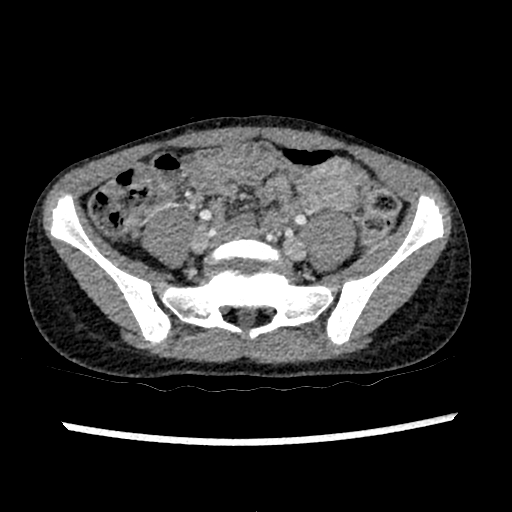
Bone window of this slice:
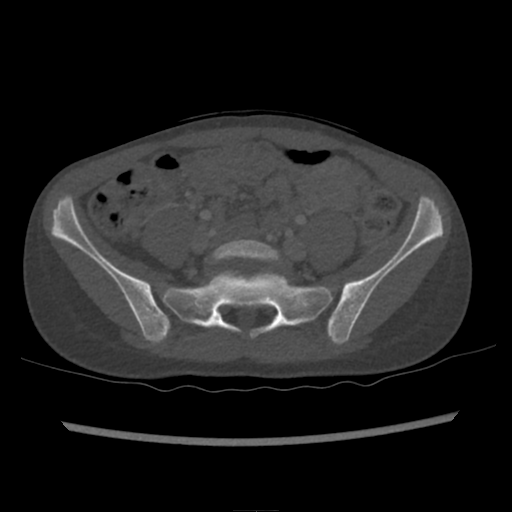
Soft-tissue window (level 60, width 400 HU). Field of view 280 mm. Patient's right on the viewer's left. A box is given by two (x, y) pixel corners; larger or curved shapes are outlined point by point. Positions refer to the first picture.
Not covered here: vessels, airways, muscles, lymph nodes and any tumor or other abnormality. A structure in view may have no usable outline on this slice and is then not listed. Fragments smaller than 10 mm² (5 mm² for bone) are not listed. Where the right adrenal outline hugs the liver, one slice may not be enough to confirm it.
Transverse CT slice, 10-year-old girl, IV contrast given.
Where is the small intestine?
Outline (257, 139) (287, 148) (332, 148) (363, 167) (371, 179) (359, 191) (359, 204) (347, 213) (336, 209) (320, 209) (312, 214) (297, 213) (280, 228) (220, 238) (215, 232) (214, 213) (206, 196) (191, 186) (181, 157) (229, 142).
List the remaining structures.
Large intestine: outline (164, 151) (173, 153) (179, 159) (184, 177) (179, 188) (123, 237) (110, 238) (101, 234) (88, 213) (87, 202) (92, 194) (128, 166) (137, 162) (146, 164) (156, 153); (351, 180)-(403, 248)
Bones: outline (66, 195) (71, 196) (78, 221) (95, 248) (118, 269) (150, 285) (157, 306) (169, 320) (169, 329) (163, 339) (158, 342) (146, 339) (114, 279) (79, 248) (52, 235) (52, 210) (58, 200); outline (225, 271) (236, 271) (237, 276) (246, 277) (271, 272) (282, 275) (293, 286) (324, 286) (330, 290) (332, 299) (312, 320) (296, 325) (281, 325) (254, 337) (250, 336) (250, 331) (269, 324) (277, 313) (274, 307) (221, 305) (218, 310) (222, 319) (240, 330) (232, 331) (183, 322) (162, 300) (168, 288) (203, 286); (213, 240)-(278, 260); outline (423, 195) (433, 199) (438, 207) (443, 226) (442, 236) (420, 246) (389, 271) (370, 294) (348, 339) (340, 344) (333, 342) (327, 333) (327, 324) (340, 299) (343, 285) (348, 281) (373, 273) (398, 250) (410, 230) (419, 199)
Skin surface: outline (239, 115) (289, 116) (331, 126) (422, 165) (443, 183) (465, 227) (471, 279) (461, 322) (440, 350) (414, 365) (371, 375) (301, 378) (194, 375) (134, 379) (85, 369) (49, 345) (34, 323) (24, 284) (28, 225) (34, 206) (48, 183) (80, 160) (139, 138) (196, 120)